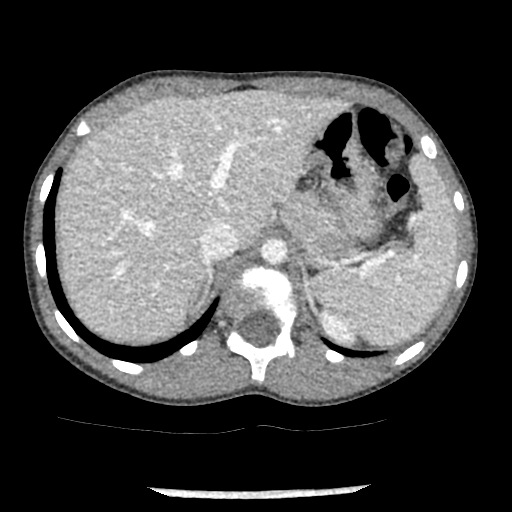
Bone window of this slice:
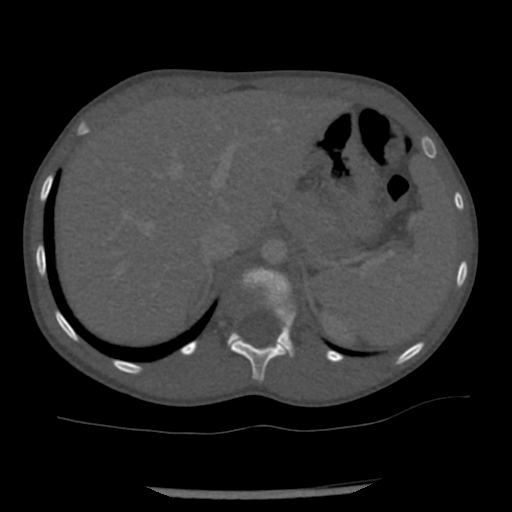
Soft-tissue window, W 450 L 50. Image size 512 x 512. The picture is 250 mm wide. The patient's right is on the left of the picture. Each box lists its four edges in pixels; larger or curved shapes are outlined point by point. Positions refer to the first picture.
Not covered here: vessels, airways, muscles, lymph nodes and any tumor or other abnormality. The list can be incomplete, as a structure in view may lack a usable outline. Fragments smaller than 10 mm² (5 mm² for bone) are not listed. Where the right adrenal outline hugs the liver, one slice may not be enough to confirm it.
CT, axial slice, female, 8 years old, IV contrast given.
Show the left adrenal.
Outline (302, 265) (305, 265) (306, 267) (311, 295) (318, 311) (318, 314) (316, 316) (311, 310) (305, 292) (302, 277).
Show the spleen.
Outline (416, 154) (421, 154) (433, 165) (451, 202) (458, 233) (454, 271) (440, 309) (424, 328) (398, 343) (374, 344) (367, 341) (343, 315) (315, 297) (311, 279) (331, 271) (353, 272) (363, 279) (414, 244) (422, 210) (421, 193) (409, 166).
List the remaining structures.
Vertebral canal: left=239, top=310, right=279, bottom=344
Right lung: outline (58, 175) (53, 203) (55, 270) (65, 303) (77, 321) (90, 334) (104, 342) (116, 346) (145, 348) (168, 342) (179, 336) (190, 329) (213, 306) (209, 320) (194, 339) (164, 357) (152, 361) (127, 361) (99, 351) (76, 332) (56, 304) (46, 269) (44, 209)
Left lung: left=335, top=347, right=365, bottom=354
Liver: outline (254, 90) (303, 98) (349, 99) (351, 102) (319, 125) (292, 188) (271, 205) (266, 226) (250, 245) (242, 247) (238, 227) (224, 217) (214, 218) (202, 227) (197, 248) (204, 269) (203, 285) (198, 298) (186, 311) (182, 325) (173, 334) (153, 342) (128, 344) (94, 332) (71, 305) (58, 263) (57, 205) (72, 157) (103, 128) (153, 100) (203, 99)
Stomach: outline (348, 109) (355, 114) (357, 146) (366, 168) (375, 179) (374, 198) (384, 226) (375, 242) (357, 243) (354, 240) (340, 222) (326, 194) (321, 171) (315, 166) (304, 165) (319, 128)
Pancreas: outline (297, 192) (314, 192) (319, 196) (352, 238) (352, 244) (347, 249) (328, 259) (322, 259) (306, 251) (293, 238) (282, 221) (280, 211) (288, 199)
Large bowel: outline (363, 106) (373, 106) (387, 114) (413, 140) (413, 147) (399, 163) (399, 169) (410, 183) (410, 198) (401, 211) (388, 219) (385, 218) (384, 211) (377, 200) (378, 179) (374, 164) (359, 143) (357, 114) (359, 108)
Right adrenal: outline (206, 266) (210, 266) (213, 268) (213, 281) (202, 306) (195, 313) (188, 315) (188, 312) (197, 304) (203, 292) (207, 280) (207, 273) (205, 268)
Left kidney: left=317, top=309, right=356, bottom=346
Bone: left=35, top=244, right=45, bottom=276; left=39, top=174, right=52, bottom=201; left=54, top=311, right=78, bottom=341; left=77, top=121, right=89, bottom=135; left=112, top=360, right=142, bottom=374; left=180, top=341, right=197, bottom=355; outline (255, 267) (272, 269) (283, 274) (290, 283) (291, 294) (289, 297) (295, 307) (295, 315) (289, 332) (294, 354) (292, 357) (286, 353) (272, 358) (265, 367) (262, 381) (252, 377) (249, 360) (232, 351) (227, 343) (231, 333) (235, 332) (254, 347) (265, 348) (274, 345) (281, 332) (281, 320) (271, 307) (267, 307) (265, 303) (261, 302) (264, 301) (265, 297) (261, 292) (262, 288) (260, 286) (255, 289) (245, 288) (241, 283) (244, 272); left=325, top=350, right=343, bottom=362; left=395, top=342, right=424, bottom=364; left=421, top=135, right=436, bottom=158; left=453, top=191, right=463, bottom=210; left=455, top=260, right=467, bottom=287
Body surface (skin): outline (156, 70) (302, 70) (351, 74) (393, 88) (420, 113) (459, 170) (471, 198) (477, 232) (475, 273) (467, 299) (446, 336) (425, 360) (384, 387) (331, 405) (296, 405) (259, 395) (199, 405) (170, 405) (114, 389) (75, 367) (53, 347) (34, 314) (26, 277) (24, 232) (33, 183) (52, 146) (80, 110) (116, 84)